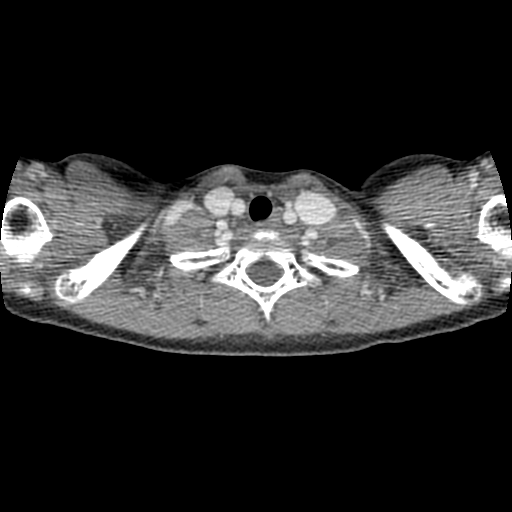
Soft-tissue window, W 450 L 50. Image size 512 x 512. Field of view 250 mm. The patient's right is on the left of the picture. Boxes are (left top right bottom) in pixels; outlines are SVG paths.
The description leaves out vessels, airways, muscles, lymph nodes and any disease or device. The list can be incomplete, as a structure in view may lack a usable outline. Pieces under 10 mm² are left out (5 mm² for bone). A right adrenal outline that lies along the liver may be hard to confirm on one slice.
Axial CT, girl, 7 years old, with intravenous and oral contrast.
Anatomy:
Spinal canal: outline M258 261L274 262L280 269V275L278 279L269 285H261L253 281L250 278L248 271L250 266Z
Esophagus: (256 203 281 227)
Bones: outline M14 198H26L33 203L40 211L51 233L50 239L28 261H20L15 255L7 254L2 248L1 237L4 210L6 205Z; outline M130 237H133L134 240L119 262L106 278L88 294L77 301H68L56 292V282L60 277L70 270L84 266L101 251Z; outline M221 246L225 247L228 250V256L221 261L204 267H197L185 270L175 266L171 261V258L175 254H180L184 252H204L213 250Z; outline M244 248L258 253L257 258L247 266L246 274L255 284L263 287L273 285L283 275L282 267L269 255L270 252L279 250L288 251L300 266L303 264V256L311 253L346 262L355 266L357 270L352 275L341 277L317 267H310L308 272L316 282L295 287L283 293L266 314L260 304L249 294L215 280L217 274L230 264L237 253Z; (257 232 274 238); outline M391 228L398 230L419 244L450 279L461 283L464 281V276L466 275L472 278L478 285V288L471 295L470 301L468 303H458L443 295L430 285L394 242L389 233Z; outline M497 195L503 197V207L508 216L511 243L510 257L504 254L501 250L495 249L488 243L484 242L478 236L482 208L493 196Z
Skin surface: outline M80 153L115 158L161 179L180 178L219 165H239L266 171L310 170L344 184L358 183L385 164L414 154L486 158L495 168L510 208V300L495 316L454 331L346 353L292 357L170 353L31 321L17 315L1 299V206L14 173L24 160H53Z